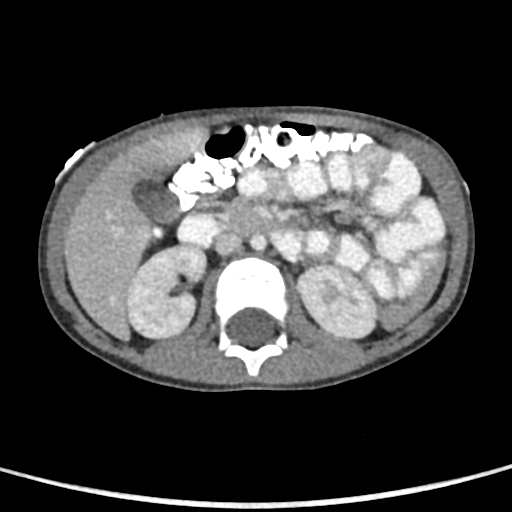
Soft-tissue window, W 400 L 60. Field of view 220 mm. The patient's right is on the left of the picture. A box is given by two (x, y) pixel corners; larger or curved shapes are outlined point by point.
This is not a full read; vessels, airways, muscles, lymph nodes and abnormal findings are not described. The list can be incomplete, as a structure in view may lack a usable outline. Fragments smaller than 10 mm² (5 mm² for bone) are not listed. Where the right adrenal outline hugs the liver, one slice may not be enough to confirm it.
Axial CT image, male aged 2, with contrast.
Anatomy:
[{"structure": "liver", "location": ["outline (189, 126) (207, 128) (209, 134) (162, 179) (143, 177) (136, 180) (129, 190) (133, 204) (150, 222) (152, 236) (127, 286) (125, 308) (130, 338) (123, 341) (101, 328) (78, 300) (64, 249) (66, 229) (90, 182) (114, 156) (138, 142)"]},
{"structure": "right kidney", "location": ["outline (181, 244) (200, 249) (206, 258) (205, 268) (200, 278) (193, 283) (188, 281) (184, 273) (178, 272) (176, 275) (179, 281) (167, 294) (175, 297) (184, 291) (188, 292) (195, 301) (193, 313) (180, 332) (166, 337) (149, 337) (140, 333) (130, 321) (130, 285) (143, 263) (161, 250)"]},
{"structure": "gallbladder", "location": ["(131, 179)-(180, 226)"]},
{"structure": "large bowel", "location": ["(152, 223)-(165, 243)", "outline (275, 120) (352, 128) (368, 133) (375, 141) (356, 151) (335, 150) (321, 160) (299, 159) (288, 168) (270, 162) (253, 165) (241, 171) (228, 187) (203, 196) (192, 208) (182, 211) (180, 199) (168, 186) (170, 179) (215, 131) (229, 124) (269, 124)", "outline (444, 253) (444, 263) (441, 275) (433, 293) (422, 310) (416, 317) (402, 327) (393, 330) (385, 329) (380, 322) (378, 311) (379, 306) (381, 304) (389, 305) (406, 302) (414, 297) (426, 282)"]},
{"structure": "duodenum", "location": ["(177, 211)-(228, 249)", "(269, 228)-(305, 262)"]},
{"structure": "small bowel", "location": ["(198, 199)-(230, 212)", "outline (378, 142) (400, 152) (418, 167) (420, 191) (435, 199) (446, 231) (443, 249) (425, 280) (410, 298) (393, 302) (377, 301) (363, 282) (341, 265) (332, 262) (313, 264) (304, 258) (307, 231) (316, 229) (331, 234) (347, 230) (371, 256) (378, 256) (372, 241) (384, 218) (363, 190) (337, 188) (312, 201) (293, 202) (260, 202) (240, 195) (236, 190) (238, 177) (256, 166) (271, 164) (288, 170) (299, 161) (320, 162) (335, 152) (355, 153) (368, 144)"]},
{"structure": "pancreas", "location": ["outline (237, 197) (246, 198) (252, 201) (255, 204) (258, 216) (262, 220) (277, 221) (280, 222) (281, 225) (275, 226) (265, 233) (258, 231) (254, 232) (244, 238) (232, 232) (229, 227) (229, 214) (231, 209) (231, 201) (232, 199)"]},
{"structure": "vertebral canal", "location": ["(232, 310)-(272, 345)"]},
{"structure": "left kidney", "location": ["outline (321, 265) (337, 266) (350, 273) (373, 300) (375, 322) (373, 328) (364, 336) (352, 338) (328, 331) (304, 303) (297, 290) (298, 278) (303, 272)"]},
{"structure": "bone", "location": ["outline (245, 258) (263, 260) (276, 267) (285, 290) (283, 299) (286, 310) (282, 320) (261, 307) (247, 306) (232, 314) (225, 323) (225, 334) (230, 344) (241, 346) (251, 352) (268, 344) (275, 344) (283, 334) (285, 336) (286, 347) (281, 349) (281, 353) (267, 357) (255, 375) (248, 373) (241, 358) (227, 356) (226, 351) (219, 348) (220, 316) (216, 310) (218, 280) (229, 264)"]},
{"structure": "body surface (skin)", "location": ["outline (254, 106) (331, 107) (372, 114) (426, 134) (449, 154) (467, 186) (475, 236) (471, 276) (453, 317) (431, 340) (401, 359) (348, 381) (307, 390) (206, 392) (180, 389) (126, 373) (85, 350) (64, 332) (52, 316) (42, 293) (38, 271) (42, 217) (64, 165) (88, 144) (156, 116) (199, 108)"]}]